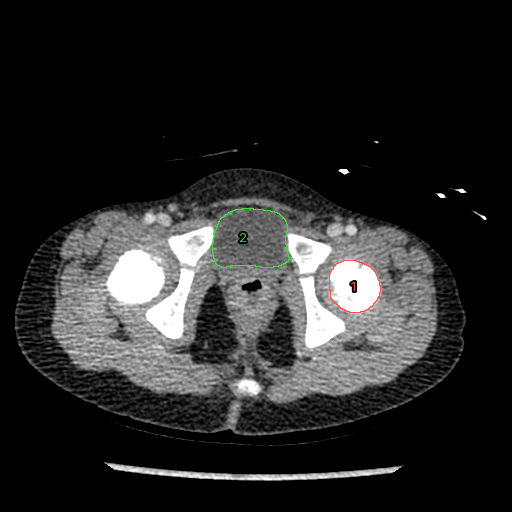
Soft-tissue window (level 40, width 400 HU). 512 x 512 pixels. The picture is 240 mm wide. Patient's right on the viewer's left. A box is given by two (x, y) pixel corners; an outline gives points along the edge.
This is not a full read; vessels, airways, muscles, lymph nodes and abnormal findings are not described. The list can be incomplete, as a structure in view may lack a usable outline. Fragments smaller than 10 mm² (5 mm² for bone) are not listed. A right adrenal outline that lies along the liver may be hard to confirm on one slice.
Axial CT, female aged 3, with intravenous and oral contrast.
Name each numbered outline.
1: head of the left femur
2: bladder
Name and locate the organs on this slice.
- Bladder: outline (242, 208) (274, 211) (285, 219) (288, 261) (273, 267) (254, 265) (221, 267) (215, 263) (212, 242) (218, 221) (228, 212)
- Rectum: outline (245, 272) (265, 274) (279, 283) (279, 296) (269, 320) (248, 341) (242, 341) (238, 336) (223, 295) (223, 285) (226, 279)
- Head of the right femur: outline (133, 248) (143, 248) (155, 253) (164, 269) (163, 282) (157, 293) (147, 301) (138, 304) (127, 303) (116, 298) (106, 287) (106, 281) (121, 255)
- Head of the left femur: outline (343, 260) (362, 262) (370, 266) (377, 275) (380, 285) (379, 296) (373, 305) (364, 311) (346, 311) (340, 308) (330, 298) (329, 273) (336, 263)
- Remaining bones: outline (182, 268) (193, 271) (194, 273) (184, 304) (182, 320) (183, 330) (178, 338) (171, 338) (164, 335) (147, 320) (146, 312) (172, 294) (178, 286) (181, 273) (180, 270); outline (203, 227) (210, 227) (212, 230) (212, 238) (209, 247) (198, 258) (194, 266) (187, 263) (181, 263) (170, 247) (168, 240) (173, 236) (180, 236); (239, 380)-(258, 393); outline (290, 234) (302, 236) (315, 242) (324, 244) (331, 249) (325, 259) (317, 265) (314, 271) (300, 273) (299, 266) (289, 251) (288, 237); outline (310, 276) (313, 278) (315, 297) (320, 305) (344, 323) (344, 330) (342, 332) (331, 337) (326, 342) (312, 348) (308, 347) (305, 342) (307, 312) (304, 293) (300, 282) (300, 278) (307, 278)
- Body surface (skin): outline (230, 168) (260, 168) (284, 174) (341, 206) (395, 224) (431, 246) (449, 268) (464, 311) (463, 345) (450, 372) (418, 397) (383, 413) (336, 427) (269, 437) (189, 433) (149, 425) (87, 403) (39, 373) (19, 346) (14, 320) (24, 275) (40, 245) (62, 226) (90, 212) (115, 204) (163, 198) (209, 174)